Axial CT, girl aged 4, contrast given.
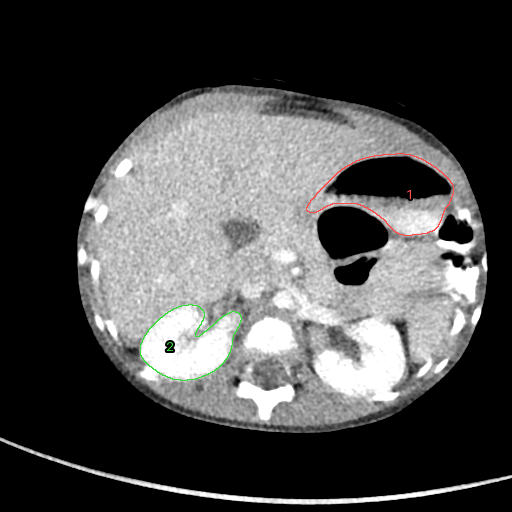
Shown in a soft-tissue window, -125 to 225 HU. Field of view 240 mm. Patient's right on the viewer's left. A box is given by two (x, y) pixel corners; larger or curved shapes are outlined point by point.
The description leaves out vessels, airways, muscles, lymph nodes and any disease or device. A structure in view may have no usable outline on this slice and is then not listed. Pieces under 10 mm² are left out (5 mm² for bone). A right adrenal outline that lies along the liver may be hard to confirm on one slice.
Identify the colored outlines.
1: stomach
2: right kidney
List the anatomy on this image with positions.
[{"structure": "spinal canal", "location": ["(251, 357)-(284, 385)"]},
{"structure": "liver", "location": ["outline (228, 112) (342, 124) (400, 146) (403, 150) (353, 159) (338, 169) (299, 211) (276, 227) (262, 228) (255, 220) (241, 215) (224, 216) (219, 221) (218, 231) (232, 247) (232, 277) (225, 293) (212, 301) (185, 302) (169, 308) (151, 323) (135, 346) (129, 347) (114, 325) (102, 284) (100, 248) (110, 205) (135, 163) (160, 139) (193, 118)"]},
{"structure": "gallbladder", "location": ["(221, 217)-(257, 245)"]},
{"structure": "spleen", "location": ["(408, 298)-(451, 362)"]},
{"structure": "stomach", "location": ["outline (396, 153) (425, 160) (453, 185) (449, 204) (434, 230) (399, 234) (374, 212) (356, 203) (333, 203) (316, 212) (306, 210) (316, 193) (345, 166) (365, 157)"]},
{"structure": "pancreas", "location": ["outline (296, 223) (307, 224) (312, 228) (316, 241) (328, 261) (331, 276) (339, 290) (337, 298) (331, 303) (322, 304) (311, 297) (305, 285) (302, 263) (298, 256) (287, 247) (280, 247) (273, 254) (278, 269) (276, 276) (266, 279) (249, 278) (248, 259) (254, 249) (280, 228)", "(391, 298)-(422, 320)"]},
{"structure": "duodenum", "location": ["outline (263, 232) (270, 233) (249, 253) (246, 259) (247, 275) (243, 283) (237, 289) (232, 289) (230, 285) (235, 275) (232, 264) (232, 256) (239, 249) (252, 244)"]},
{"structure": "small intestine", "location": ["outline (337, 205) (356, 205) (368, 210) (395, 238) (434, 242) (438, 248) (435, 259) (440, 273) (436, 286) (386, 315) (338, 319) (331, 306) (340, 297) (340, 289) (313, 224) (317, 213)"]},
{"structure": "large intestine", "location": ["outline (451, 210) (469, 222) (474, 230) (474, 242) (465, 269) (468, 290) (464, 301) (460, 304) (435, 291) (442, 279) (442, 272) (437, 260) (440, 249) (435, 240) (435, 235) (447, 213)"]},
{"structure": "right kidney", "location": ["outline (188, 304) (197, 305) (204, 312) (196, 336) (231, 311) (238, 312) (241, 320) (233, 335) (230, 352) (218, 368) (195, 379) (172, 379) (157, 372) (143, 360) (140, 344) (148, 329) (160, 317) (173, 308)"]},
{"structure": "left kidney", "location": ["outline (370, 318) (389, 322) (397, 330) (406, 364) (405, 376) (397, 386) (386, 391) (361, 395) (341, 392) (328, 384) (314, 367) (310, 346) (311, 329) (323, 329) (329, 337) (330, 348) (341, 351) (357, 362) (360, 359) (360, 344) (346, 335) (345, 326)"]},
{"structure": "bones", "location": ["(79, 249)-(86, 263)", "(86, 199)-(107, 222)", "(91, 260)-(99, 280)", "(95, 315)-(116, 337)", "(114, 159)-(131, 177)", "(141, 369)-(157, 380)", "outline (244, 381) (265, 391) (274, 390) (280, 387) (290, 385) (293, 390) (293, 395) (289, 401) (279, 401) (271, 409) (269, 417) (267, 419) (262, 419) (259, 416) (257, 404) (251, 398) (245, 398) (237, 394) (240, 384)", "(244, 318)-(296, 353)", "(369, 391)-(397, 400)", "(418, 357)-(431, 375)", "(435, 359)-(447, 372)", "(450, 310)-(464, 335)", "(458, 209)-(470, 221)", "(466, 267)-(478, 301)", "(472, 308)-(479, 323)", "(482, 258)-(485, 269)"]},
{"structure": "skin surface", "location": ["outline (221, 83) (278, 86) (395, 112) (433, 134) (463, 168) (479, 206) (488, 254) (489, 271) (483, 309) (473, 336) (457, 363) (432, 388) (400, 412) (360, 427) (319, 433) (257, 431) (199, 421) (170, 411) (140, 393) (115, 369) (97, 343) (82, 308) (76, 275) (76, 235) (90, 187) (118, 144) (152, 111) (186, 90)"]}]